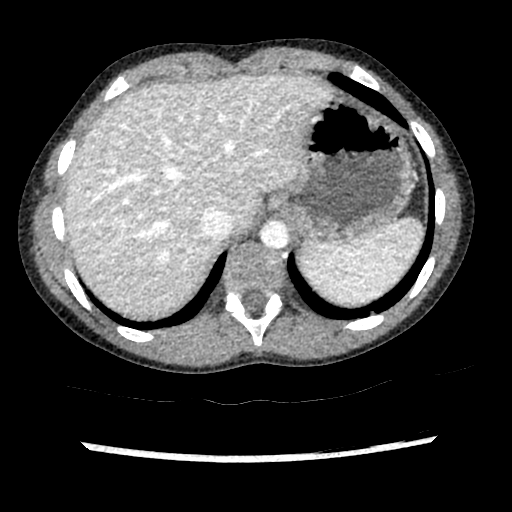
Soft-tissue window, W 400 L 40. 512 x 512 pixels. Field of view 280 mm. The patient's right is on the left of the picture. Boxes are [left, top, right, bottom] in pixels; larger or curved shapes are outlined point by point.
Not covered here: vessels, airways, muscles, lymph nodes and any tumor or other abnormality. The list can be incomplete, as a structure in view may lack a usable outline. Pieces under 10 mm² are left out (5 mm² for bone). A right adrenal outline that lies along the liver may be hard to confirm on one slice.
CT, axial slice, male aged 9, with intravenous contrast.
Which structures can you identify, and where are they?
The liver is at outline 242,73 300,74 319,82 335,95 319,103 309,115 303,136 300,171 296,178 266,194 250,231 220,251 191,299 161,319 138,321 126,318 107,307 92,292 76,266 64,214 64,190 78,145 101,111 129,90 151,83 206,81. The right lung is at outline 221,256 224,256 223,266 221,268 221,272 219,274 217,282 208,293 203,304 197,312 184,321 174,323 172,325 160,325 150,328 138,328 116,320 103,309 107,309 111,313 117,315 128,322 135,322 138,324 143,322 150,322 153,324 161,320 166,320 186,307 198,295 198,293 206,283 215,264. The spinal canal is at [240, 288, 267, 312]. Stomach at outline 337,97 372,112 402,135 411,158 409,199 397,216 366,231 340,237 301,239 296,234 292,217 272,207 269,201 275,192 292,186 299,178 304,166 309,122 318,107. Left lung: outline 431,217 432,235 429,252 415,280 409,288 392,305 385,309 380,311 368,309 365,315 347,318 323,315 306,302 292,280 289,271 289,262 291,258 297,273 309,290 327,304 345,310 357,310 360,308 367,308 371,304 376,304 380,299 391,292 412,269 426,240; outline 334,74 344,76 380,94 397,111 403,119 404,123 399,123 389,115 377,109 373,105 367,103 336,84 331,79 331,75. Spleen at outline 404,216 412,216 422,222 423,239 405,273 376,299 358,307 341,307 323,298 304,277 299,265 299,249 303,241 350,238. Skeleton at [51, 207, 64, 239]; [57, 140, 75, 174]; outline 66,269 68,269 77,280 89,304 89,308 85,307 78,301 68,286 64,277 64,270; [105, 77, 128, 99]; outline 121,326 149,333 152,336 152,338 150,340 143,342 136,342 128,339 118,331 118,327; outline 230,292 238,295 238,299 244,308 244,315 247,318 253,320 258,320 266,314 265,307 271,295 276,294 279,297 281,305 277,313 270,320 263,331 261,336 261,343 259,345 256,345 254,343 252,334 249,330 232,315 232,312 226,309 227,296; [346, 315, 383, 330]; [351, 66, 378, 89]; outline 430,258 433,258 434,264 429,277 422,288 414,296 410,297 411,291 415,285 422,268; outline 412,122 419,124 430,137 434,145 434,154 432,156 427,154 416,137 411,127; [435, 189, 445, 223]. The outer skin contour is at outline 284,38 330,40 365,52 405,84 446,130 469,177 474,215 467,249 445,291 417,322 400,334 361,354 323,365 258,363 210,373 178,373 128,361 80,337 52,312 34,289 24,268 18,243 18,215 24,188 51,135 90,83 109,65 132,52 180,42 243,44.